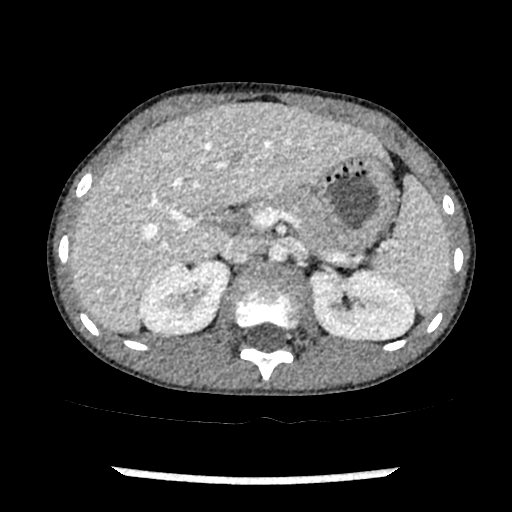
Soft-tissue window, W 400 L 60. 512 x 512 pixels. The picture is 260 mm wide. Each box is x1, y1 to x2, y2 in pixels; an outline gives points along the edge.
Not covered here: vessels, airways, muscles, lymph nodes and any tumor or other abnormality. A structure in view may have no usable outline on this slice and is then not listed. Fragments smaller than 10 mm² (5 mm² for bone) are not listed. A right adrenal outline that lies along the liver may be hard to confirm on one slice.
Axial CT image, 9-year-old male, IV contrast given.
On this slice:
| Structure | Location |
|---|---|
| Vertebral canal | x1=248 y1=324 x2=286 y2=351 |
| Liver | outline [246, 102, 292, 106, 359, 128, 381, 143, 393, 167, 371, 153, 348, 153, 311, 181, 245, 199, 203, 215, 199, 219, 202, 222, 218, 226, 228, 234, 222, 247, 200, 261, 179, 261, 156, 273, 138, 299, 138, 331, 119, 333, 104, 327, 80, 299, 71, 270, 74, 230, 90, 193, 118, 159, 160, 125, 208, 108] |
| Spleen | outline [407, 173, 414, 176, 429, 194, 443, 223, 448, 244, 445, 283, 436, 304, 425, 315, 418, 311, 413, 298, 403, 286, 374, 268, 375, 261, 391, 241, 401, 205, 403, 179] |
| Stomach | outline [353, 154, 374, 156, 386, 166, 393, 180, 395, 201, 391, 218, 382, 234, 366, 248, 351, 252, 340, 247, 332, 233, 318, 192, 318, 183, 331, 165] |
| Pancreas | outline [296, 188, 308, 188, 316, 194, 333, 240, 338, 247, 329, 250, 324, 259, 309, 248, 297, 220, 289, 213, 275, 209, 263, 209, 250, 213, 246, 209, 246, 205, 249, 202, 258, 198] |
| Right kidney | outline [210, 260, 225, 264, 229, 270, 229, 279, 209, 324, 197, 331, 175, 336, 161, 336, 147, 329, 140, 317, 139, 305, 148, 284, 159, 273, 176, 264, 182, 263, 190, 270] |
| Left kidney | outline [361, 269, 374, 270, 389, 277, 411, 299, 414, 318, 403, 334, 383, 340, 350, 340, 330, 333, 319, 323, 313, 306, 311, 275, 316, 271, 324, 271, 342, 279] |
| Bone | x1=58 y1=237 x2=67 y2=260; x1=76 y1=174 x2=91 y2=195; x1=80 y1=315 x2=97 y2=334; x1=126 y1=340 x2=145 y2=349; x1=236 y1=293 x2=290 y2=326; outline [247, 348, 252, 348, 267, 354, 277, 350, 283, 350, 290, 353, 292, 359, 289, 362, 279, 363, 272, 370, 270, 375, 267, 378, 264, 378, 259, 368, 253, 362, 241, 357, 241, 352]; x1=385 y1=340 x2=403 y2=350; x1=428 y1=314 x2=441 y2=331; x1=442 y1=196 x2=453 y2=213; x1=454 y1=249 x2=463 y2=269 |
| Body surface (skin) | outline [212, 82, 290, 84, 363, 98, 396, 115, 442, 161, 467, 206, 473, 227, 475, 260, 471, 286, 459, 317, 446, 337, 425, 358, 394, 377, 352, 391, 320, 395, 225, 395, 171, 389, 130, 375, 98, 358, 73, 334, 54, 300, 47, 265, 50, 223, 66, 182, 89, 152, 135, 107, 168, 90] |